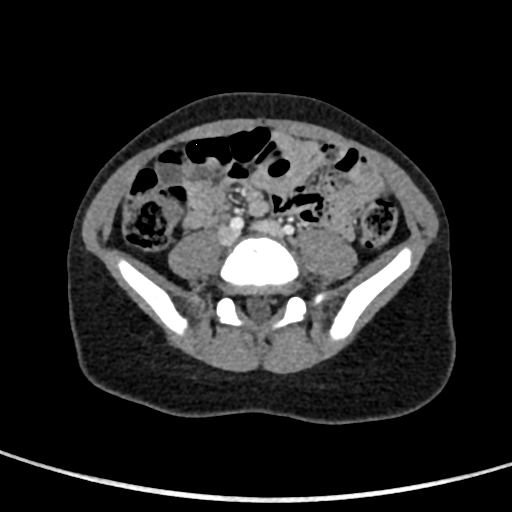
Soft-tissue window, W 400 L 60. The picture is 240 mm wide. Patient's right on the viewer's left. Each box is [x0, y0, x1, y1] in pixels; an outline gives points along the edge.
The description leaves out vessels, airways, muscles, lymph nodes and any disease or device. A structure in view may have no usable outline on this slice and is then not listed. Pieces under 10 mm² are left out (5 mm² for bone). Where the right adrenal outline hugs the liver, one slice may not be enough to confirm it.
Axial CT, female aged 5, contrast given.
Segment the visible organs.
Large intestine: outline 141,167 152,168 164,185 181,184 186,189 187,213 175,227 173,243 162,252 149,252 131,247 122,240 120,234 121,205 133,174; [155, 147, 183, 165]; [360, 196, 399, 250]
Small intestine: outline 258,125 309,139 354,146 376,166 387,181 389,191 375,196 361,210 354,241 319,225 302,224 291,215 256,217 249,207 246,188 241,183 234,183 228,189 232,209 229,219 200,229 182,228 183,221 190,214 188,186 179,181 165,183 154,164 183,167 186,163 185,142
Skeleton: outline 122,260 127,262 165,292 177,313 186,321 186,326 182,333 180,334 171,329 127,282 118,265; [217, 298, 240, 325]; outline 264,237 277,242 290,254 297,267 297,275 285,283 261,286 253,284 238,285 223,278 221,275 222,268 234,248 249,238; outline 293,297 300,298 305,304 305,312 302,315 302,318 298,321 290,322 280,326 275,326 284,317 287,303; outline 405,248 410,252 410,264 408,267 370,301 358,316 351,331 346,336 334,339 330,330 350,292 384,268
Outer skin contour: outline 229,92 287,93 331,104 386,138 432,184 443,205 449,229 456,354 446,384 424,406 392,419 339,425 261,413 183,417 112,395 95,386 84,375 69,325 66,265 73,221 86,190 106,162 147,127 190,102